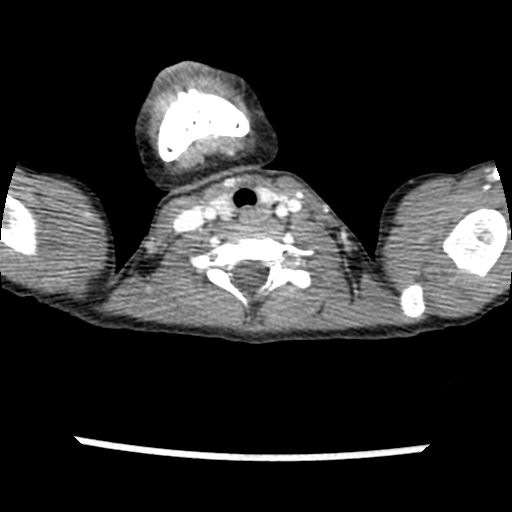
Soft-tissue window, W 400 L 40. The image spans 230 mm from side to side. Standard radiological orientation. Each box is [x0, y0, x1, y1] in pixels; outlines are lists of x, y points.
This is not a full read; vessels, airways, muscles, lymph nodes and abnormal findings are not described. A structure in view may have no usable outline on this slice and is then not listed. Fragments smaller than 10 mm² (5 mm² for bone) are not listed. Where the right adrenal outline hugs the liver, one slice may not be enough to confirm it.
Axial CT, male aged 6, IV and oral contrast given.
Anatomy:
The vertebral canal is at [234, 261, 266, 289]. The esophagus is at [239, 208, 269, 224]. Bone: [1, 196, 35, 254]; outline 191,91 195,91 201,97 212,96 227,102 243,116 247,123 247,130 242,135 207,133 191,140 173,159 165,159 160,152 159,144 162,125 168,112 179,102 180,94 188,95; outline 263,237 270,238 285,246 312,252 310,254 295,255 284,249 281,253 283,259 280,265 283,268 307,272 309,277 307,286 300,287 288,280 272,289 268,286 263,288 270,274 270,266 261,259 241,259 230,268 228,268 228,264 222,266 209,265 199,268 192,262 193,258 201,255 206,255 209,261 213,262 217,254 211,252 217,246 226,243 237,244 240,239 262,239; outline 209,269 219,269 226,273 228,275 230,283 245,299 245,303 230,291 211,281 207,275 207,271; [401, 285, 424, 316]; outline 479,209 492,209 498,212 503,217 508,231 500,254 483,276 458,267 443,247 443,243 454,228 467,215. Body surface (skin) at outline 181,61 214,66 247,82 274,129 281,165 311,187 364,239 374,234 390,195 408,180 476,165 493,169 510,207 507,211 511,229 510,296 472,322 410,337 244,343 98,327 2,288 1,205 14,177 23,170 60,173 81,181 103,205 115,241 122,251 131,250 141,240 154,213 157,196 138,155 135,123 155,78 166,67.